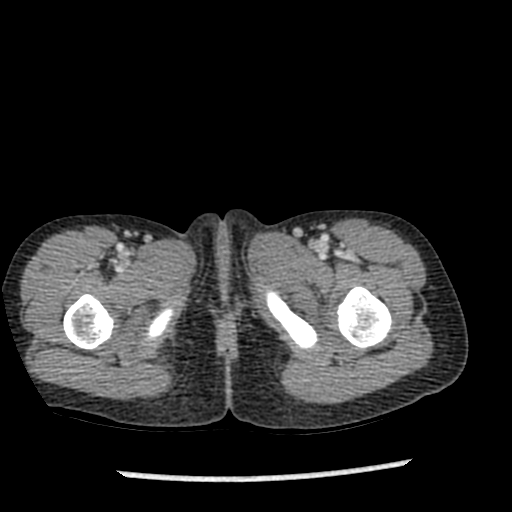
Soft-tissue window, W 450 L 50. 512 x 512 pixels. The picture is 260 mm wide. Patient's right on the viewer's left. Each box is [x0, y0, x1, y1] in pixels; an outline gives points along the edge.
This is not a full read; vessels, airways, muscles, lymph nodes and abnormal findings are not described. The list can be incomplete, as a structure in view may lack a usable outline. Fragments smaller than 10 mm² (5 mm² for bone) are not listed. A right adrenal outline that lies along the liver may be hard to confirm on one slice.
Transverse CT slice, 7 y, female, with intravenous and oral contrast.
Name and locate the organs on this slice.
[{"structure": "upper right femur", "location": ["[63, 294, 113, 348]"], "area": "area 5.1 cm²"},
{"structure": "upper left femur", "location": ["[338, 286, 390, 347]"], "area": "area 6.2 cm²"},
{"structure": "remaining bones", "location": ["[148, 309, 172, 337]", "outline 269,292 274,292 294,314 311,326 316,334 317,339 311,347 300,347 270,311 267,304 267,294"]},
{"structure": "body surface (skin)", "location": ["outline 231,210 242,210 266,221 279,221 320,210 368,210 388,213 409,222 433,247 463,312 467,356 459,376 441,391 396,411 350,425 314,430 264,428 233,419 194,427 144,427 70,411 50,403 36,386 22,359 1,299 1,279 21,243 42,225 67,216 125,214 182,227 199,216"]}]